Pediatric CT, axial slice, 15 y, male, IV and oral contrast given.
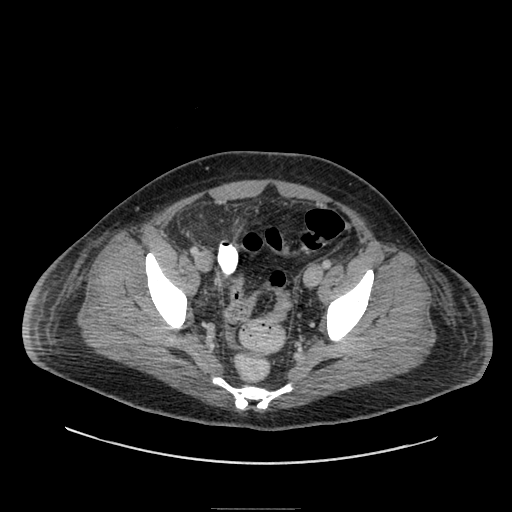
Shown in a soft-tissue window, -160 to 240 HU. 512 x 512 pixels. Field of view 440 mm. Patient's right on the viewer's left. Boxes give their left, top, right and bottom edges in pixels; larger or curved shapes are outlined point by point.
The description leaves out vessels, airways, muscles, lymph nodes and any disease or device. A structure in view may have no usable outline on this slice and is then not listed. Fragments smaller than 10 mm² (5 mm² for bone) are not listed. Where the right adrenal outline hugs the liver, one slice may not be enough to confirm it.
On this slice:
- Small intestine: left=217, top=239, right=238, bottom=274
- Large intestine: outline (277, 268) (283, 268) (288, 276) (285, 289) (291, 296) (292, 306) (286, 318) (282, 322) (266, 315) (275, 301) (275, 293) (271, 289) (267, 289) (260, 294) (250, 315) (244, 321) (237, 325) (226, 324) (224, 321) (224, 312) (230, 303) (228, 284) (231, 280) (240, 273) (244, 273) (243, 294) (246, 297) (272, 270); outline (311, 207) (331, 208) (341, 214) (347, 224) (343, 232) (318, 252) (310, 255) (283, 257) (266, 246) (256, 253) (248, 253) (241, 248) (240, 238) (244, 233) (251, 230) (260, 232) (266, 227) (274, 225) (283, 233) (287, 247) (291, 251) (299, 250) (302, 246) (300, 232) (304, 227) (304, 212)
- Rectum: left=235, top=316, right=285, bottom=383
- Skeleton: outline (149, 253) (153, 254) (162, 273) (181, 290) (186, 297) (185, 318) (178, 328) (172, 327) (162, 317) (151, 298) (147, 285) (147, 274) (145, 269) (145, 258); outline (214, 378) (221, 378) (229, 386) (235, 389) (241, 389) (244, 387) (254, 387) (263, 389) (268, 392) (275, 392) (288, 384) (291, 387) (291, 389) (272, 398) (265, 408) (259, 408) (257, 406) (262, 400) (260, 398) (256, 399) (248, 397) (244, 398) (247, 402) (246, 406) (243, 408) (239, 408) (235, 404) (235, 396) (223, 386) (214, 383); outline (368, 270) (373, 272) (373, 282) (364, 312) (357, 323) (342, 338) (338, 340) (331, 339) (327, 332) (327, 309) (329, 305) (335, 299) (353, 289)
- Outer skin contour: outline (234, 150) (317, 156) (350, 170) (377, 189) (402, 216) (427, 251) (466, 279) (482, 299) (493, 343) (478, 379) (423, 403) (367, 419) (259, 431) (247, 427) (205, 425) (143, 411) (36, 365) (24, 348) (22, 319) (28, 297) (43, 272) (102, 217) (156, 177) (197, 158)